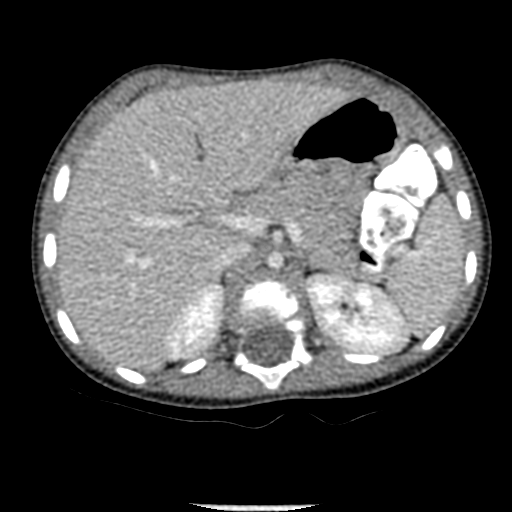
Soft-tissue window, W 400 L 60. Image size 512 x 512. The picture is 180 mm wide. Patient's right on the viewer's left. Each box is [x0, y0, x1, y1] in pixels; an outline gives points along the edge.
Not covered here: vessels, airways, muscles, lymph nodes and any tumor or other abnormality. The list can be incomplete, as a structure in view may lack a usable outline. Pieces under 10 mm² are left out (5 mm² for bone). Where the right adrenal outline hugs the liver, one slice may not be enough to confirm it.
Axial CT, female under 2 years old, IV and oral contrast given.
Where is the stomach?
Outline 361,96 380,100 397,119 399,138 389,155 368,166 298,161 291,157 294,141 310,123 332,108.
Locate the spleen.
Outline 440,194 447,197 459,221 463,267 450,315 437,327 417,336 408,316 387,290 387,278 392,263 415,246 414,238 421,216.
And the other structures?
- Liver: outline 226,81 322,83 340,87 345,93 293,132 277,163 247,198 244,214 248,234 222,274 193,286 175,307 161,335 162,365 155,370 145,370 111,359 90,347 80,336 59,277 62,219 80,160 102,127 137,100 179,87
- Right kidney: outline 216,283 221,285 224,304 223,321 217,336 210,345 194,355 165,361 163,340 168,325 194,293
- Spinal canal: [246, 328, 291, 364]
- Pancreas: outline 270,187 298,190 337,210 345,219 351,236 353,258 350,263 347,266 334,263 301,219 282,213 269,213 259,208 256,204 259,195
- Left kidney: outline 316,273 339,274 373,284 385,291 409,325 410,334 406,344 399,351 385,355 349,351 331,344 317,325 306,290 306,279
- Large intestine: outline 412,142 419,143 426,151 437,176 437,186 423,206 410,236 392,251 382,273 372,273 356,262 360,212 379,171
- Skeleton: [43, 234, 56, 266]; [53, 166, 69, 201]; [57, 311, 78, 342]; [116, 366, 144, 383]; [182, 358, 205, 372]; outline 298,337 300,337 299,339 301,341 303,349 311,357 311,359 306,363 299,361 296,367 291,369 281,378 275,388 272,389 267,387 258,377 244,371 241,368 242,366 240,364 237,364 235,361 238,355 241,354 246,358 249,363 264,368 275,367 289,361 292,358 292,350; outline 269,281 278,283 280,285 280,288 285,291 287,298 289,299 293,297 295,299 297,303 297,309 294,312 286,317 281,318 277,310 273,306 251,306 248,303 248,301 244,298 245,293 248,290 250,290 257,284; [344, 353, 379, 363]; [422, 326, 444, 349]; [434, 146, 452, 169]; [456, 191, 470, 219]; [465, 252, 476, 282]
- Outer skin contour: outline 323,58 365,65 409,88 443,121 469,160 488,215 491,263 481,306 465,335 445,357 418,376 376,393 351,398 195,410 135,399 89,378 69,360 54,339 38,302 31,267 31,225 36,195 48,161 68,127 103,88 142,66 181,64 254,68